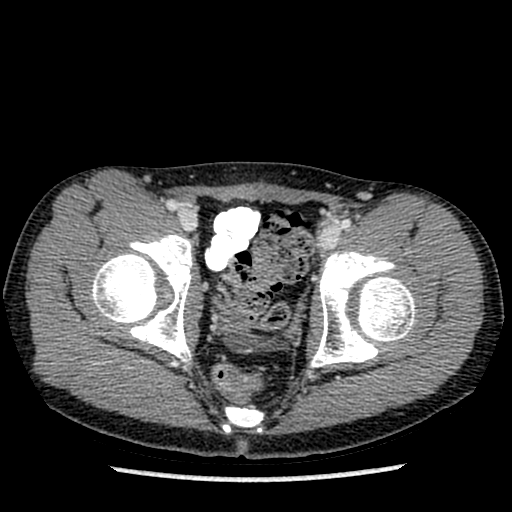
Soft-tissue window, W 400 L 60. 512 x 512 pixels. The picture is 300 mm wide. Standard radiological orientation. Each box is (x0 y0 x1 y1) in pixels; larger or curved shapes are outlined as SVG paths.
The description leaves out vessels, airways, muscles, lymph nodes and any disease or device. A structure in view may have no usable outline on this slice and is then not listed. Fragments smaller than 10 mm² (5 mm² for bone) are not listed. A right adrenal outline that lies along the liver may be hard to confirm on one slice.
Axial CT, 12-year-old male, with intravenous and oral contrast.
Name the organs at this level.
Right femoral head, small intestine, rectum, large intestine and left femoral head.
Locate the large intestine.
Outline M276 209L294 210L308 218H316L317 224L311 231L314 251L308 258L306 275L296 283L285 284L274 299L288 302L292 310L289 322L277 330L253 328L260 337L257 349L251 354L234 353L225 347L217 330L213 313L216 283L218 277L229 269V255L247 250L258 233L262 218Z.
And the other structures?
- Right femoral head: outline M119 256H134L142 259L151 273L154 285V299L148 312L129 321H116L107 316L98 307L93 295V283L98 272L107 262Z
- Small intestine: outline M236 206H246L259 211L261 216L257 230L248 240L246 249L231 251L227 254L226 266L218 271H211L204 261V250L215 234L213 220L218 213L227 212Z
- Rectum: outline M215 362H228L236 364L249 372H260L264 379L263 389L261 391L254 392L251 395V400L247 403H232L217 391L212 382L210 370Z
- Left femoral head: outline M382 278H390L401 284L409 292L413 303V317L408 331L401 338L390 342L371 340L363 331L359 320L361 295L364 287L369 282Z
- Other bones: outline M169 235L179 236L190 244L192 263L189 273L191 277L183 310V331L190 354L182 352L180 354L186 361L130 333L133 327L143 326L158 312L168 308L175 297L167 274L150 256L134 249L130 244L133 242L147 244Z; outline M228 407L246 408L249 410L253 409L260 412L263 415L261 420L255 425L241 426L233 423L229 419L226 414V408Z; outline M350 252L363 256L371 255L393 264V267L387 270L358 279L347 289L344 313L349 325L378 352L372 358L360 362L342 361L312 366L324 328L320 280L325 264L333 254Z
- Skin surface: outline M229 161L304 164L366 180L408 184L432 192L462 211L477 227L491 251L503 301V315L495 344L471 391L429 419L379 441L337 453L266 461L208 459L147 449L90 431L53 409L37 388L22 359L1 296V286L16 242L34 207L56 184L92 168L168 167Z